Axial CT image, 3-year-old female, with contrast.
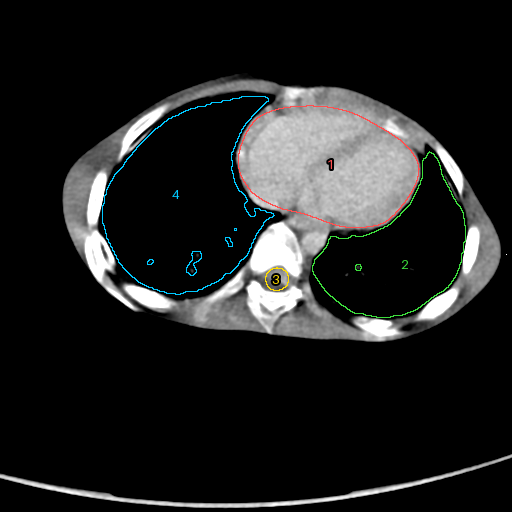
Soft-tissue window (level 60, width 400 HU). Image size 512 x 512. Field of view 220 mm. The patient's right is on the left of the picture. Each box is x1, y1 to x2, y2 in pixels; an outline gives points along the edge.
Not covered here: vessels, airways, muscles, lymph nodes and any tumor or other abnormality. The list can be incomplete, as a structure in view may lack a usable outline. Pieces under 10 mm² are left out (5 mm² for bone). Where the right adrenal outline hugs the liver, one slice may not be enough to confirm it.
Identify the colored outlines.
1: heart
2: left lung
3: vertebral canal
4: right lung
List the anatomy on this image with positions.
- Vertebral canal: x1=265 y1=267 x2=288 y2=290
- Right lung: outline [241, 96, 265, 96, 268, 101, 245, 124, 235, 143, 231, 153, 234, 181, 247, 199, 244, 206, 251, 216, 255, 214, 254, 208, 274, 215, 263, 223, 247, 255, 238, 265, 202, 289, 175, 294, 138, 282, 118, 262, 106, 238, 102, 205, 110, 181, 136, 147, 168, 118, 190, 108] with a hole [193, 251, 199, 251, 201, 257, 193, 263, 196, 271, 191, 275, 186, 268, 192, 260]; area 40.7 cm²
- Left lung: outline [429, 151, 437, 158, 443, 178, 463, 212, 465, 241, 457, 273, 448, 287, 413, 311, 390, 317, 354, 313, 321, 286, 312, 271, 314, 259, 330, 236, 362, 236, 386, 226, 398, 216, 410, 203, 420, 183, 422, 160]; area 25.0 cm²
- Heart: outline [306, 105, 333, 107, 357, 114, 394, 135, 411, 150, 418, 163, 417, 180, 405, 202, 388, 220, 366, 227, 339, 226, 272, 205, 247, 187, 239, 172, 238, 153, 249, 126, 257, 117, 271, 110]; area 31.1 cm²
- Esophagus: x1=289 y1=214 x2=308 y2=229
- Bone: x1=84 y1=230 x2=113 y2=280; outline [101, 172, 104, 173, 106, 177, 103, 196, 97, 219, 95, 223, 90, 225, 87, 216, 89, 195, 96, 176]; x1=107 y1=287 x2=132 y2=306; outline [162, 107, 164, 109, 160, 115, 130, 143, 128, 148, 121, 156, 120, 153, 122, 148, 122, 142, 129, 129, 141, 118]; outline [126, 286, 136, 286, 154, 292, 170, 302, 170, 304, 168, 307, 151, 307, 146, 305, 134, 298, 126, 290]; outline [240, 272, 240, 277, 243, 283, 235, 293, 226, 293, 212, 301, 209, 300, 209, 298, 224, 288, 227, 283]; outline [253, 281, 257, 282, 264, 290, 269, 292, 285, 292, 292, 286, 301, 291, 301, 297, 295, 300, 295, 304, 291, 308, 281, 314, 270, 330, 265, 329, 261, 325, 259, 319, 252, 312, 248, 304, 248, 286]; x1=250 y1=222 x2=301 y2=276; x1=286 y1=89 x2=303 y2=98; outline [359, 317, 364, 317, 369, 320, 388, 321, 391, 323, 389, 327, 391, 329, 394, 329, 397, 333, 393, 335, 384, 336, 380, 339, 373, 334, 366, 334, 365, 330, 360, 328, 354, 322, 354, 320]; x1=385 y1=120 x2=403 y2=135; outline [453, 288, 457, 290, 457, 294, 452, 303, 444, 311, 433, 318, 419, 317, 425, 307, 432, 300]; outline [438, 147, 446, 152, 446, 154, 452, 160, 452, 162, 460, 172, 462, 178, 462, 187, 460, 192, 437, 151]; x1=463 y1=227 x2=479 y2=273
- Body surface (skin): outline [249, 71, 359, 84, 392, 100, 421, 121, 461, 170, 495, 227, 499, 260, 482, 290, 441, 323, 408, 337, 382, 342, 308, 340, 201, 329, 141, 313, 111, 297, 81, 260, 66, 229, 62, 193, 71, 167, 90, 147, 155, 103, 202, 82]